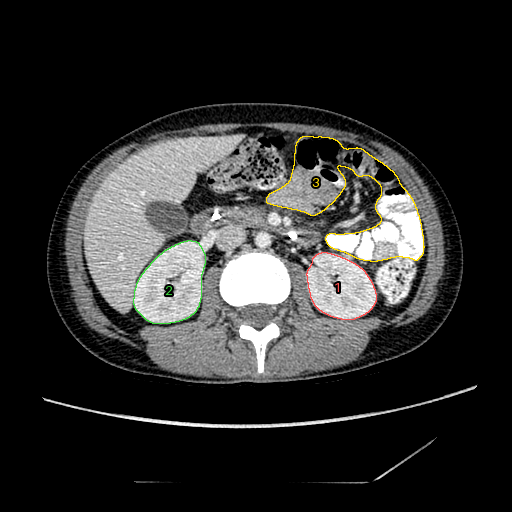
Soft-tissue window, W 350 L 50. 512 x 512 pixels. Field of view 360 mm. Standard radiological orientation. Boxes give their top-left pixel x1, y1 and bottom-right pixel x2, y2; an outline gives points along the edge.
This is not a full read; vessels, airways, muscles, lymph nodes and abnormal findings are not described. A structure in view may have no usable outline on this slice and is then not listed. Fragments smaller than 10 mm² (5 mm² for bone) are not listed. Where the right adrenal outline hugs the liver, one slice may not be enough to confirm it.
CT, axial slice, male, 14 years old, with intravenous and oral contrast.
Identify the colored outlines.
1: left kidney
2: right kidney
3: small intestine
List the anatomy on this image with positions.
- Spinal canal: x1=241 y1=304 x2=271 y2=326
- Liver: outline [234, 134, 244, 137, 218, 163, 203, 173, 195, 172, 195, 182, 180, 203, 152, 198, 143, 205, 145, 221, 165, 239, 136, 276, 129, 310, 118, 312, 96, 286, 84, 252, 84, 224, 100, 185, 123, 160, 159, 142]
- Gallbladder: x1=145 y1=200 x2=187 y2=237
- Duodenum: outline [219, 205, 254, 207, 261, 211, 264, 220, 271, 226, 307, 228, 319, 232, 321, 239, 311, 247, 302, 247, 270, 231, 237, 223, 223, 223, 201, 234, 193, 233, 190, 230, 189, 220, 192, 215]
- Small intestine: outline [302, 136, 329, 137, 344, 148, 361, 148, 394, 172, 419, 215, 424, 247, 417, 260, 401, 256, 363, 260, 327, 244, 325, 237, 329, 233, 359, 232, 380, 222, 375, 204, 381, 187, 368, 175, 358, 176, 351, 169, 339, 165, 345, 186, 331, 204, 315, 215, 266, 202, 269, 193, 290, 179, 295, 145]
- Large intestine: outline [261, 134, 279, 138, 282, 156, 289, 171, 288, 178, 274, 189, 239, 187, 224, 192, 211, 190, 205, 181, 206, 174, 244, 141]; x1=374 y1=259 x2=417 y2=306
- Right kidney: outline [187, 240, 198, 242, 205, 254, 199, 306, 185, 319, 170, 323, 152, 323, 134, 307, 136, 283, 159, 254]
- Left kidney: outline [321, 252, 345, 258, 365, 271, 376, 293, 376, 301, 368, 312, 354, 319, 341, 319, 322, 312, 314, 305, 310, 297, 306, 273, 312, 258]
- Skeleton: outline [242, 255, 275, 257, 283, 264, 289, 277, 289, 293, 283, 301, 275, 304, 257, 302, 235, 306, 222, 297, 220, 280, 223, 271, 231, 260, 235, 260]; outline [271, 323, 274, 323, 278, 327, 279, 335, 272, 338, 266, 344, 264, 352, 263, 371, 259, 372, 255, 347, 250, 340, 240, 337, 239, 327, 241, 325, 248, 325, 257, 331, 261, 331]
- Outer skin contour: outline [234, 102, 295, 104, 342, 114, 401, 144, 434, 176, 457, 222, 463, 270, 451, 310, 422, 345, 395, 359, 330, 377, 214, 385, 141, 375, 113, 367, 89, 352, 68, 330, 50, 293, 46, 254, 54, 215, 75, 174, 104, 147, 152, 120, 187, 108]